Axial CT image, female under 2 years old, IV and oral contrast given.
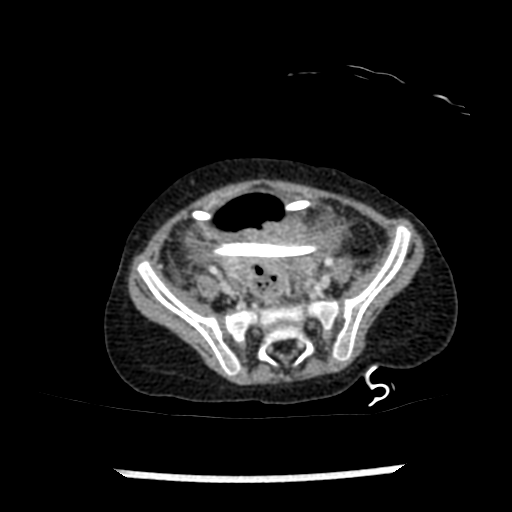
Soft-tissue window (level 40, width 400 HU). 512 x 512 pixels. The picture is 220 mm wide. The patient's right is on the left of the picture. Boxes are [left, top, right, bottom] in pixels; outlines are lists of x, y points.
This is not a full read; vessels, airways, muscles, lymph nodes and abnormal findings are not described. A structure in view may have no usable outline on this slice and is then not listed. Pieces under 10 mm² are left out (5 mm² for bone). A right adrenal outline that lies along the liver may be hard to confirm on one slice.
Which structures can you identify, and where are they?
| Organ or tissue | Where |
|---|---|
| Large intestine | outline 254,188 271,190 286,200 288,215 283,222 263,231 239,235 221,234 209,226 208,216 217,204 234,194; [247, 258, 284, 305]; 7.8 cm² |
| Bones | outline 143,262 149,264 153,272 169,292 187,308 202,317 212,317 215,319 221,332 221,340 235,356 239,364 240,368 237,372 231,375 228,374 206,339 190,323 165,306 154,295 138,270 139,265; outline 316,302 335,302 337,312 329,329 325,329 316,317 308,318 304,323 302,331 309,339 311,351 300,360 301,363 296,362 308,346 294,335 274,339 265,348 265,353 275,363 273,364 260,359 258,355 265,337 259,326 249,322 243,331 243,339 240,341 234,337 226,326 226,316 242,311 253,314 262,311 291,311 302,306 309,308; outline 400,226 403,226 409,232 403,260 397,271 364,310 356,330 350,356 345,360 339,360 333,356 333,351 338,335 346,321 344,317 345,301 358,296 376,277 391,252 397,229 |
| Skin surface | outline 262,158 342,172 395,201 425,227 445,261 453,283 455,317 445,344 415,365 399,367 373,363 348,386 335,393 296,401 251,398 201,400 137,389 118,372 105,337 106,307 122,267 130,233 150,205 187,174 216,162 |